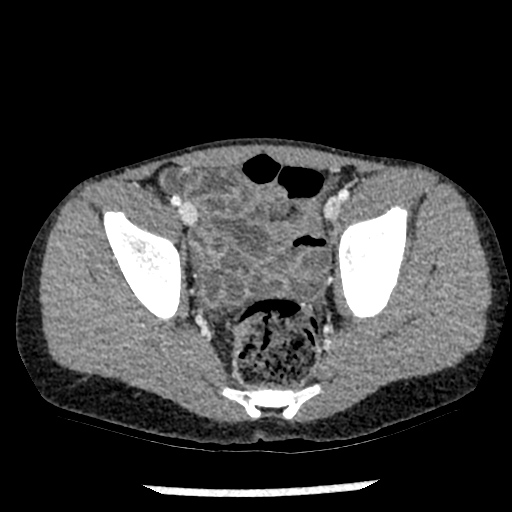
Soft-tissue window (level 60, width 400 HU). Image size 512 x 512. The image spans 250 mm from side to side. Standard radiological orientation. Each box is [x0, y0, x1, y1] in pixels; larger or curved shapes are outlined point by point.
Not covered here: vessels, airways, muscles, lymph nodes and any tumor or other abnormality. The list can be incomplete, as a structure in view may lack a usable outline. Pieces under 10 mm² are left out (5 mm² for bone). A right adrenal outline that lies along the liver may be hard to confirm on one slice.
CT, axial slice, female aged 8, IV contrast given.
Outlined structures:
Small intestine: outline 259,152 282,164 325,170 337,178 321,207 323,225 332,248 323,311 318,315 293,297 267,294 242,303 223,321 215,323 202,307 189,246 189,233 198,221 198,208 178,194 166,194 159,185 159,173 166,167 180,171 227,168 with a hole 292,203 302,212 287,220 283,215
Rectum: outline 271,296 294,300 317,318 321,338 319,368 309,382 298,387 252,389 232,375 226,324 243,305
Skeleton: outline 108,211 122,212 135,226 170,241 177,251 180,261 180,295 177,309 172,316 165,319 158,317 134,294 106,235 104,214; outline 315,385 319,386 319,392 303,402 294,415 290,418 286,418 283,415 283,412 288,407 287,405 274,407 257,404 254,407 260,412 260,414 257,417 252,417 240,403 230,399 222,393 225,388 238,390 241,392 271,389 282,391 290,390 295,393; outline 396,206 407,213 405,245 396,283 387,303 379,312 359,317 350,309 343,294 339,267 340,240 349,226 381,216
Outer skin contour: outline 257,137 304,140 416,162 443,174 478,203 491,223 510,269 510,300 489,358 473,387 458,400 430,413 362,437 325,443 194,443 113,425 66,411 51,403 33,380 16,338 16,311 24,266 32,243 49,214 74,187 107,170 202,142